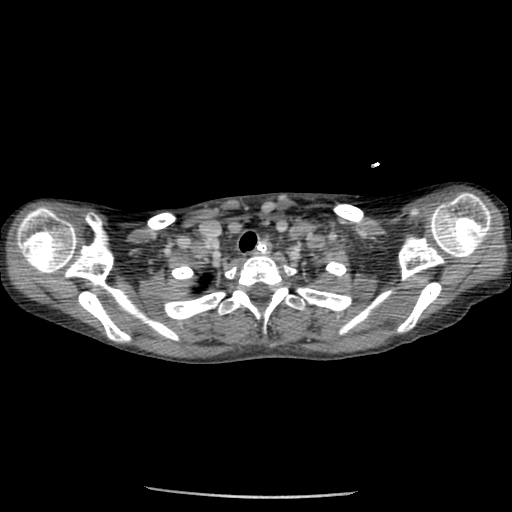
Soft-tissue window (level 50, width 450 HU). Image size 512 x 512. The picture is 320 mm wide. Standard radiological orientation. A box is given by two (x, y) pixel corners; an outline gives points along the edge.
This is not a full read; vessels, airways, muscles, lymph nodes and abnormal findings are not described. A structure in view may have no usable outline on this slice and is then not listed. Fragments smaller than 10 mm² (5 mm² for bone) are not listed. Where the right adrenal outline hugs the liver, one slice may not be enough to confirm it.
Transverse CT slice, male, 12 years old, with intravenous and oral contrast.
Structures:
The spinal canal is at outline (260, 283) (265, 285) (270, 290) (271, 293) (270, 298) (262, 303) (258, 303) (252, 300) (249, 295) (250, 288) (253, 285). The right lung is at (203, 275)-(209, 281). Esophagus: (253, 238)-(271, 255). Bones: outline (41, 208) (65, 220) (73, 229) (75, 238) (71, 257) (62, 266) (50, 272) (41, 271) (32, 265) (18, 243) (21, 224) (29, 214); outline (89, 212) (93, 212) (98, 216) (101, 222) (100, 227) (105, 237) (104, 245) (113, 259) (111, 268) (104, 280) (105, 284) (122, 291) (140, 313) (147, 319) (164, 325) (177, 336) (177, 339) (172, 339) (161, 334) (140, 317) (123, 308) (103, 286) (94, 284) (84, 277) (66, 276) (65, 273) (67, 270) (82, 254) (82, 247) (91, 245) (96, 237) (95, 231) (86, 219) (86, 215); outline (85, 291) (88, 291) (95, 295) (111, 321) (121, 331) (129, 336) (130, 338) (128, 340) (116, 340) (108, 336) (103, 324) (80, 304) (78, 297) (82, 292); outline (166, 213) (169, 213) (174, 217) (174, 220) (170, 224) (160, 229) (152, 229) (148, 225) (148, 221) (152, 217); outline (238, 289) (245, 293) (251, 304) (256, 308) (259, 313) (258, 318) (249, 308) (241, 304) (229, 312) (219, 313) (219, 302) (214, 307) (195, 313) (183, 319) (173, 318) (169, 316) (165, 310) (165, 305) (169, 302) (194, 300) (214, 292) (223, 292) (224, 295) (220, 300) (221, 302) (229, 299); (172, 265)-(192, 279); (225, 267)-(235, 278); outline (255, 256) (265, 256) (271, 259) (276, 266) (281, 280) (276, 284) (272, 285) (260, 280) (255, 281) (249, 285) (241, 284) (239, 282) (239, 279) (243, 266) (250, 258); outline (280, 287) (286, 287) (287, 293) (289, 295) (297, 297) (302, 300) (302, 308) (297, 309) (287, 304) (286, 298) (284, 297) (271, 311) (265, 323) (265, 311) (270, 304) (272, 296) (275, 291); (284, 266)-(295, 274); outline (299, 288) (309, 288) (321, 292) (345, 295) (350, 298) (350, 303) (345, 308) (338, 311) (328, 307) (319, 306) (314, 303) (310, 303) (303, 297) (297, 291); (326, 261)-(346, 276); outline (341, 204) (348, 204) (358, 208) (363, 214) (361, 219) (358, 222) (355, 222) (339, 216) (334, 209); outline (387, 291) (390, 291) (390, 293) (383, 300) (374, 306) (364, 319) (347, 331) (340, 333) (340, 330) (347, 323) (365, 310) (378, 296); outline (433, 282) (438, 283) (441, 287) (440, 292) (436, 298) (421, 312) (413, 326) (403, 331) (398, 331) (398, 328) (409, 317) (412, 312) (422, 290) (428, 284); outline (411, 238) (424, 238) (427, 247) (434, 249) (443, 261) (441, 263) (416, 271) (405, 279) (403, 279) (399, 254) (407, 241); outline (463, 194) (470, 194) (481, 200) (489, 213) (489, 224) (488, 229) (475, 248) (466, 256) (457, 256) (439, 245) (432, 232) (431, 224) (434, 211) (440, 204) (452, 202). Skin surface: outline (454, 181) (486, 189) (509, 212) (510, 286) (478, 303) (451, 325) (379, 353) (334, 360) (267, 357) (224, 363) (169, 361) (125, 351) (37, 317) (21, 308) (1, 287) (1, 225) (32, 200) (60, 198) (141, 212) (273, 192) (380, 196).